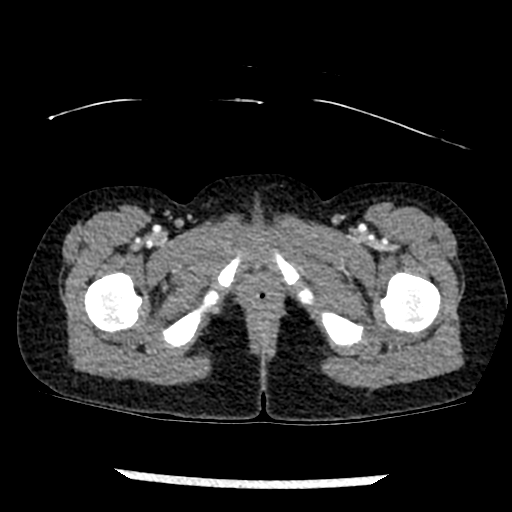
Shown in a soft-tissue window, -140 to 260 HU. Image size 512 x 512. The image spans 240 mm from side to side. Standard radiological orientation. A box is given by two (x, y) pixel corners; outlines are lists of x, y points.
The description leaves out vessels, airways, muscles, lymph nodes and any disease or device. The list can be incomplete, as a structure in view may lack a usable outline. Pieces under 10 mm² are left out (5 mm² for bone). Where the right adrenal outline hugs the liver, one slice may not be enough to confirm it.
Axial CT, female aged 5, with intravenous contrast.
Outlined structures:
The rectum is at (255, 309)-(270, 334). The upper right femur is at (85, 273)-(141, 329). The upper left femur is at outline (398, 273) (426, 280) (437, 290) (437, 311) (431, 322) (423, 329) (417, 331) (398, 329) (392, 326) (386, 319) (381, 300) (387, 295) (390, 280). The remaining bones are at outline (211, 291) (214, 291) (218, 297) (215, 303) (206, 307) (200, 313) (199, 322) (192, 337) (187, 342) (179, 346) (173, 346) (168, 343) (164, 339) (164, 330) (184, 316) (199, 309) (204, 304) (204, 299) (206, 295); (217, 258)-(239, 287); (276, 254)-(299, 284); (299, 289)-(312, 303); (322, 312)-(362, 345). The body surface (skin) is at outline (254, 173) (288, 176) (325, 194) (366, 183) (414, 183) (443, 194) (467, 215) (493, 255) (507, 291) (507, 304) (487, 362) (466, 394) (427, 411) (355, 423) (295, 425) (264, 417) (240, 423) (201, 423) (134, 415) (72, 401) (52, 391) (33, 374) (18, 342) (19, 297) (36, 248) (64, 207) (87, 192) (112, 186) (144, 186) (176, 198) (187, 198) (222, 178).